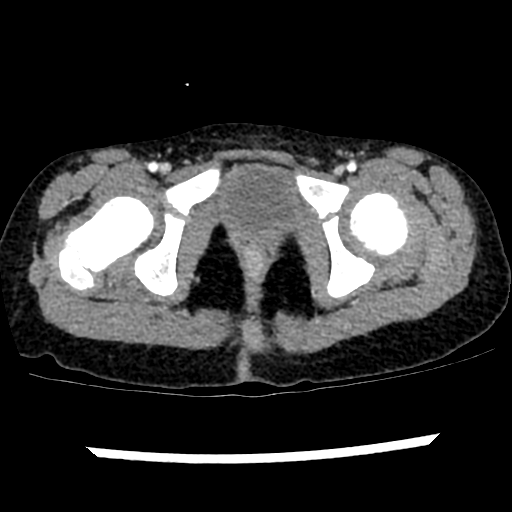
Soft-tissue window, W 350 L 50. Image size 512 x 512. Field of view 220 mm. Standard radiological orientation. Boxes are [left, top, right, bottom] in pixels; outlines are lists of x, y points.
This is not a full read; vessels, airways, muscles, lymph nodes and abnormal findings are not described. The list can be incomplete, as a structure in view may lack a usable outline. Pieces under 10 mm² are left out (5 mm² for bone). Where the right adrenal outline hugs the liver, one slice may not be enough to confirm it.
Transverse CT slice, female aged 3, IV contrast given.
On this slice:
| Structure | Location |
|---|---|
| Urinary bladder | outline 245,164 278,166 289,172 303,211 303,222 299,228 282,234 245,236 234,233 225,226 219,210 220,184 230,170 |
| Rectum | [243, 246, 262, 281] |
| Uterus and cervix | [240, 237, 270, 247] |
| Right proximal femur | outline 116,197 129,197 142,203 153,218 151,231 140,243 101,269 94,271 85,267 93,278 93,285 77,288 62,278 59,269 60,252 70,233 85,224 106,202 |
| Left femoral head | outline 380,193 390,196 397,202 407,227 407,236 403,244 388,254 382,254 367,248 352,233 349,223 352,210 362,198 |
| Other bones | outline 167,213 175,218 182,219 184,224 175,259 177,285 170,294 160,295 154,293 144,285 135,274 134,266 139,256 153,249 161,241 165,232 166,224 164,217; outline 209,169 215,169 218,171 218,183 215,189 206,198 194,203 189,208 186,215 180,212 168,201 166,192 169,189; outline 299,175 304,175 346,186 348,188 348,192 336,211 328,212 324,217 321,218 316,209 302,195 297,183 297,177; outline 335,216 338,218 337,231 343,246 350,253 356,257 362,258 374,268 367,282 339,297 330,295 327,289 330,280 332,261 330,247 322,225 |
| Outer skin contour | outline 230,122 283,125 330,135 402,142 431,151 454,163 477,184 493,212 510,255 510,301 485,332 441,359 402,371 327,383 285,387 154,388 97,379 23,351 1,303 4,298 0,239 1,226 36,175 54,160 78,150 160,138 |